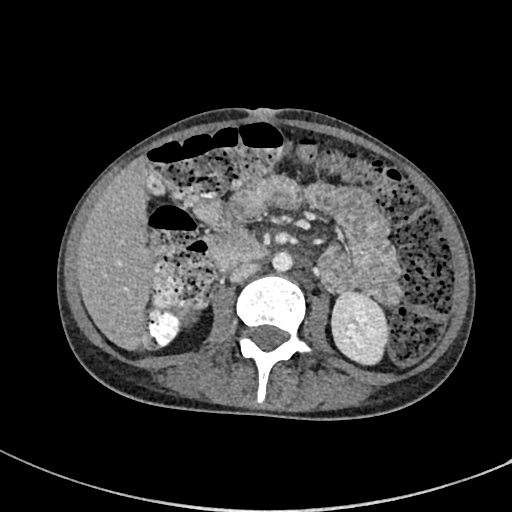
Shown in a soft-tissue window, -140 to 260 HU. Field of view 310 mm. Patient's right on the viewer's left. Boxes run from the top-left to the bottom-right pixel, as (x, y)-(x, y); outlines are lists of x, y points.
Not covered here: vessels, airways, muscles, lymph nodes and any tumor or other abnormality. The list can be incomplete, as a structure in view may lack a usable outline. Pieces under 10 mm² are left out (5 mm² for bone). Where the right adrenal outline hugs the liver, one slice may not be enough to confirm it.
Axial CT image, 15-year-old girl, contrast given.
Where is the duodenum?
Outline (229, 231) (245, 232) (263, 244) (267, 251) (253, 259) (238, 264) (228, 273) (223, 274) (217, 268) (211, 257) (207, 238) (213, 233).
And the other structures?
- Liver: outline (137, 158) (142, 163) (142, 231) (148, 254) (150, 292) (142, 313) (138, 344) (131, 350) (108, 338) (92, 319) (80, 291) (77, 258) (84, 227) (98, 197) (116, 175)
- Large bowel: outline (258, 119) (272, 122) (288, 140) (314, 137) (322, 147) (327, 145) (344, 152) (356, 152) (365, 158) (391, 164) (411, 179) (441, 218) (452, 253) (453, 301) (442, 337) (416, 364) (400, 367) (388, 354) (390, 316) (404, 293) (398, 283) (402, 267) (388, 237) (389, 219) (364, 188) (289, 157) (264, 175) (219, 198) (201, 199) (194, 204) (193, 215) (210, 230) (205, 240) (207, 256) (219, 275) (219, 281) (211, 291) (208, 306) (191, 327) (158, 349) (142, 347) (144, 314) (152, 296) (152, 266) (144, 223) (157, 206) (174, 201) (170, 197) (147, 192) (145, 152) (162, 142)
- Small bowel: outline (271, 174) (280, 174) (302, 186) (315, 181) (335, 187) (354, 186) (369, 195) (374, 207) (388, 222) (386, 238) (395, 251) (399, 267) (397, 285) (401, 295) (393, 307) (385, 309) (366, 291) (349, 289) (333, 294) (323, 287) (318, 271) (318, 260) (323, 251) (335, 243) (350, 252) (344, 229) (326, 211) (309, 207) (274, 208) (252, 222) (218, 231) (195, 214) (197, 203) (219, 200)
- Left kidney: outline (345, 292) (359, 292) (366, 295) (378, 305) (385, 317) (387, 325) (385, 348) (381, 358) (371, 365) (364, 365) (349, 358) (337, 347) (334, 341) (331, 327) (332, 313) (338, 297)
- Bone: outline (270, 276) (291, 282) (302, 293) (305, 311) (295, 335) (309, 350) (295, 351) (286, 360) (278, 360) (270, 368) (265, 395) (259, 402) (258, 367) (252, 357) (245, 357) (242, 354) (240, 341) (246, 338) (263, 352) (270, 352) (286, 342) (291, 334) (268, 323) (249, 326) (238, 315) (236, 308) (238, 298) (246, 286)
- Body surface (skin): outline (222, 108) (298, 108) (337, 118) (399, 153) (421, 170) (445, 196) (463, 227) (471, 251) (475, 303) (471, 328) (460, 358) (447, 377) (426, 396) (389, 413) (330, 421) (190, 411) (151, 405) (121, 395) (98, 381) (79, 362) (64, 333) (56, 290) (60, 244) (75, 206) (95, 179) (127, 150) (180, 120)